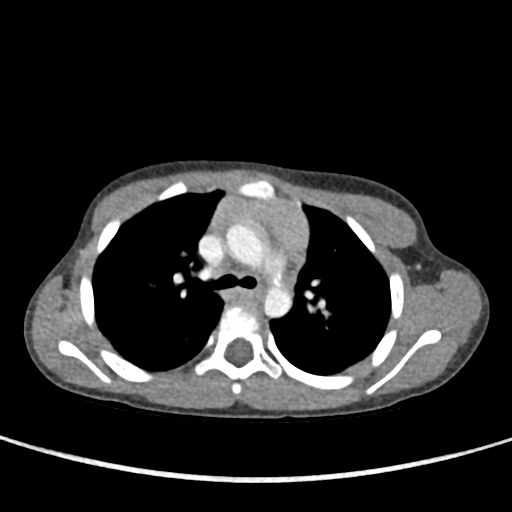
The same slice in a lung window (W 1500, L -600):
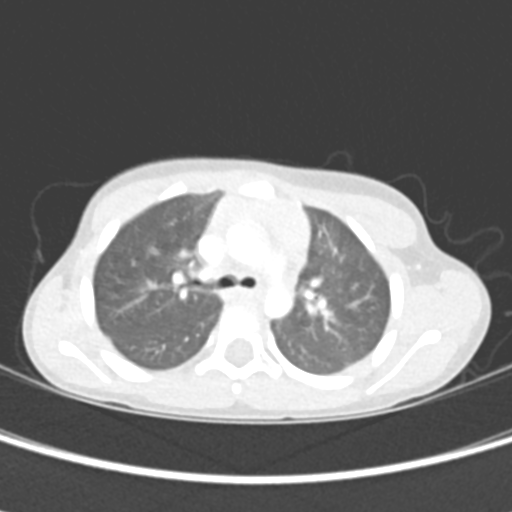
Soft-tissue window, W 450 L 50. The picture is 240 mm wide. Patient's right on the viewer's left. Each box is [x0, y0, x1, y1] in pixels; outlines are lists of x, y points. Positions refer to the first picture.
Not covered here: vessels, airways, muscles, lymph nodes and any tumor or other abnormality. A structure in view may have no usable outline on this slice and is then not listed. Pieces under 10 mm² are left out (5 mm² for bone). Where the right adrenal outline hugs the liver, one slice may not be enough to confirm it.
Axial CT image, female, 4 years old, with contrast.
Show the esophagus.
Outline 261,285 264,286 265,291 263,300 260,304 248,299 228,303 222,294 223,292 232,290 255,291.
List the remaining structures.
- Vertebral canal: [229, 342, 251, 362]
- Right lung: outline 214,193 218,199 193,250 182,248 177,253 180,260 188,260 186,272 181,269 173,272 171,285 184,300 191,281 195,279 211,284 230,276 236,283 209,290 221,301 221,309 205,342 194,355 166,369 138,365 115,347 98,324 94,299 94,270 98,259 118,231 151,206 185,194 203,196
- Left lung: outline 309,207 324,210 340,220 379,265 389,287 389,314 379,340 360,359 332,373 312,373 295,365 278,347 270,326 273,320 281,320 290,313 298,295 310,316 322,318 326,331 330,329 328,322 336,320 325,297 316,292 322,283 320,276 312,277 307,286 297,288 298,277 308,262 312,234 307,213
- Thymus: outline 228,196 237,196 248,201 287,200 291,202 301,212 307,223 307,240 302,264 296,267 283,246 259,220 253,217 239,217 220,229 211,231 210,225 218,205
- Bone: outline 61,341 66,341 74,345 110,380 109,382 105,382 102,380 79,358 72,355 63,354 59,350 58,346; [80, 278, 93, 324]; [97, 220, 119, 251]; outline 103,350 115,354 150,376 150,378 146,381 127,380 119,375 106,363 101,355; [159, 182, 185, 199]; outline 234,307 239,307 243,312 254,317 257,328 253,332 261,338 265,353 281,369 277,377 273,377 263,370 257,370 245,378 237,377 234,379 216,368 207,369 201,374 196,372 196,367 213,354 218,341 222,319 226,312 with a hole 239,336 251,342 254,353 254,358 241,368 233,366 223,357 226,345; [240, 181, 272, 198]; outline 269,334 272,336 275,346 281,355 294,367 308,374 316,376 348,376 352,379 351,381 347,385 340,388 323,389 309,385 292,377 286,372 268,347; outline 348,217 353,219 369,236 374,246 373,251 350,226 347,221; outline 429,330 437,330 440,333 440,338 436,342 424,344 416,349 393,376 371,393 368,393 367,390 386,376 400,362 419,338; [372, 331, 395, 365]; [390, 274, 403, 317]
- Body surface (skin): outline 178,160 238,160 336,172 367,178 396,191 417,211 433,242 470,270 483,287 488,302 488,319 475,350 464,365 438,387 376,413 338,419 236,422 158,415 118,403 90,399 59,387 37,367 26,345 24,319 32,296 72,243 89,205 106,185 132,170